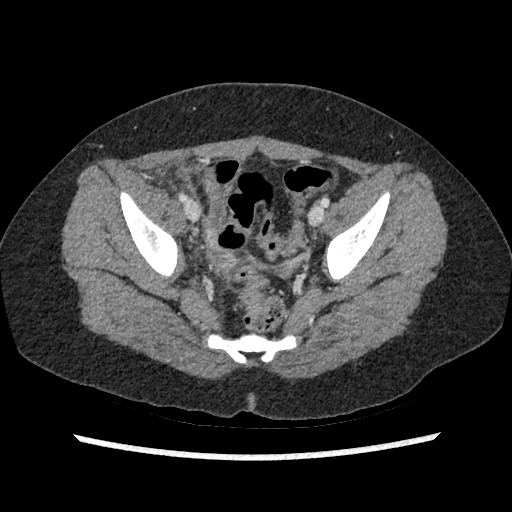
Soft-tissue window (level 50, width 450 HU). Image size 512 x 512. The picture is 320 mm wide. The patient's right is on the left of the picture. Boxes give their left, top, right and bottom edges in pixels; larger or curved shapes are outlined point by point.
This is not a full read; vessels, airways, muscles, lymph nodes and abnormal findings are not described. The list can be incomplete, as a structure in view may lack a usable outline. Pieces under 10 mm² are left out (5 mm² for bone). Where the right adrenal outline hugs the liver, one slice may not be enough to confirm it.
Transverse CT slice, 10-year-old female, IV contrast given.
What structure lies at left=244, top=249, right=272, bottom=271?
Uterus and cervix.
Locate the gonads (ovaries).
At left=207, top=252, right=229, bottom=269; left=274, top=258, right=299, bottom=279.
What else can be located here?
Small intestine: outline (219, 158) (234, 158) (240, 160) (243, 165) (235, 175) (234, 183) (224, 198) (226, 212) (225, 218) (215, 229) (210, 229) (205, 225) (205, 219) (209, 209) (209, 200) (201, 184) (200, 172) (204, 165)
Large intestine: outline (305, 163) (335, 168) (339, 175) (338, 185) (308, 198) (304, 208) (308, 240) (303, 248) (289, 257) (279, 256) (270, 261) (256, 244) (256, 232) (264, 211) (261, 206) (257, 208) (243, 254) (270, 282) (264, 300) (245, 311) (237, 299) (239, 286) (225, 275) (230, 256) (220, 251) (209, 251) (208, 241) (226, 220) (227, 197) (234, 189) (238, 174) (246, 169) (260, 170) (272, 182) (275, 188) (275, 227) (281, 233) (286, 232) (292, 222) (292, 213) (281, 177) (287, 168)
Rectum: left=242, top=294, right=286, bottom=333
Bones: outline (122, 192) (125, 192) (146, 217) (169, 234) (176, 243) (178, 256) (176, 266) (170, 275) (166, 276) (157, 272) (137, 248) (123, 215) (120, 202) (120, 194); outline (211, 335) (219, 336) (222, 339) (228, 341) (238, 340) (244, 336) (255, 335) (262, 337) (268, 341) (276, 342) (287, 336) (293, 336) (295, 338) (296, 344) (292, 348) (278, 350) (269, 361) (264, 361) (262, 359) (262, 356) (266, 352) (264, 350) (243, 351) (239, 349) (238, 352) (245, 358) (244, 362) (239, 362) (236, 361) (225, 350) (219, 348) (211, 348) (208, 345) (208, 338); outline (386, 192) (389, 194) (388, 205) (383, 221) (372, 244) (349, 273) (339, 279) (334, 279) (330, 275) (327, 266) (327, 248) (330, 242) (336, 236) (357, 223)
Skin surface: outline (222, 82) (292, 83) (330, 90) (386, 114) (425, 139) (476, 190) (510, 242) (510, 297) (495, 333) (473, 350) (431, 371) (394, 401) (340, 417) (311, 421) (274, 420) (252, 413) (216, 417) (155, 407) (72, 383) (27, 359) (16, 343) (1, 297) (1, 233) (20, 206) (49, 172) (101, 125) (162, 96)